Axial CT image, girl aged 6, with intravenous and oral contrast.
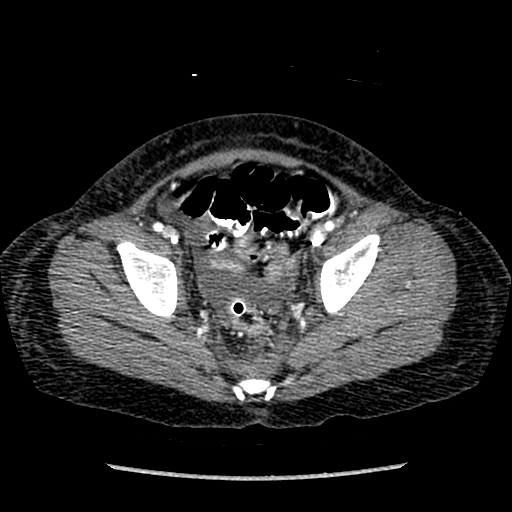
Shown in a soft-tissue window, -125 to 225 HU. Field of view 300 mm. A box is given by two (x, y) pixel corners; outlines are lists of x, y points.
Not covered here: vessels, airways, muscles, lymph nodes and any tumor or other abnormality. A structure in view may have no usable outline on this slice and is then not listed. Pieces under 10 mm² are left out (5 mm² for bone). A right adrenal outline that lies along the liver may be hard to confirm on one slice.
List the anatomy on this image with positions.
- Uterus and cervix: (214, 256)-(243, 273)
- Rectum: (224, 296)-(252, 323)
- Large intestine: outline (292, 172) (310, 174) (325, 181) (332, 191) (333, 211) (295, 241) (279, 245) (266, 244) (257, 239) (250, 231) (252, 210) (259, 208) (271, 213) (284, 212) (290, 205) (289, 175)
- Bones: outline (123, 242) (131, 242) (138, 249) (165, 258) (173, 264) (177, 280) (177, 299) (174, 310) (168, 316) (151, 312) (139, 300) (130, 286) (117, 248); outline (251, 379) (263, 380) (268, 382) (269, 387) (275, 388) (272, 396) (266, 399) (266, 389) (254, 393) (249, 393) (242, 388) (241, 392) (243, 394) (243, 398) (239, 398) (236, 395) (234, 388) (241, 388) (242, 387) (240, 384) (243, 381); outline (371, 234) (375, 234) (379, 241) (376, 256) (369, 273) (342, 307) (336, 312) (328, 311) (322, 300) (320, 289) (320, 277) (323, 266)
- Skin surface: outline (249, 112) (297, 116) (340, 132) (380, 158) (421, 196) (462, 214) (490, 241) (510, 268) (510, 298) (491, 355) (480, 377) (470, 388) (444, 401) (381, 417) (336, 417) (310, 427) (287, 429) (257, 425) (222, 429) (170, 427) (82, 407) (53, 397) (37, 386) (20, 355) (1, 298) (1, 249) (30, 225) (68, 207) (118, 161) (151, 138) (194, 120)